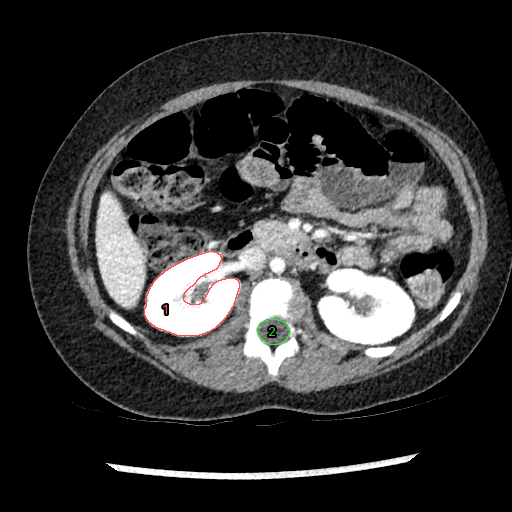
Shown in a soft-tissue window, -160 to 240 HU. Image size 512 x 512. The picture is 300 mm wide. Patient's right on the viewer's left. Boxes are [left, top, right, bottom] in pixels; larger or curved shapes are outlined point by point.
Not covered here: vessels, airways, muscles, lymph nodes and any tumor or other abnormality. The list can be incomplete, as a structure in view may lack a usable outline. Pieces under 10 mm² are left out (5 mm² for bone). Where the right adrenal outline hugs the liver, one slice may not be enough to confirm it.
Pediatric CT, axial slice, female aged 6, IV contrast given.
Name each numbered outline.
1: right kidney
2: vertebral canal
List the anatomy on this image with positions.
| Label | Position |
|---|---|
| Liver | outline 107,191 111,192 117,200 125,222 143,256 143,285 132,307 121,305 111,296 100,272 96,249 96,224 100,197 |
| Large bowel | outline 241,87 262,88 282,96 289,134 280,151 291,170 291,181 283,190 267,187 243,202 232,202 220,194 217,178 223,168 239,158 199,159 196,163 204,167 208,181 198,207 188,213 167,214 165,218 171,223 194,224 206,229 209,243 203,250 155,271 147,265 144,252 128,225 126,215 132,213 135,206 112,185 112,167 124,156 128,140 150,123 180,108; [366, 114, 384, 129]; [398, 249, 456, 308] |
| Right kidney | outline 208,251 220,254 218,267 201,276 184,293 183,299 190,304 198,304 214,282 235,278 239,282 239,288 226,317 210,331 185,336 170,333 148,322 144,315 145,298 153,281 171,266 |
| Duodenum | outline 247,227 249,227 261,240 277,246 285,246 298,243 302,241 306,236 309,238 310,242 309,245 294,260 290,260 279,253 267,251 253,244 246,247 233,257 225,257 220,251 222,243 230,235 |
| Pancreas | [252, 219, 304, 245] |
| Vertebral canal | [257, 319, 289, 344] |
| Small bowel | outline 303,91 337,101 380,139 390,128 403,128 419,137 426,153 422,182 448,191 446,214 455,235 447,244 437,249 407,250 393,262 370,269 348,265 322,273 313,260 298,270 298,258 315,244 379,247 398,231 394,227 380,225 354,228 282,210 280,201 295,178 282,149 291,133 286,108 294,96 |
| Left kidney | outline 342,268 384,276 396,283 414,304 414,316 409,327 391,339 373,344 349,341 332,333 320,314 318,303 323,297 339,296 352,310 363,316 373,313 380,306 376,298 356,288 341,292 331,290 327,284 327,276 |
| Bone | [110, 314, 135, 333]; outline 270,278 287,282 291,286 292,296 287,301 287,315 284,317 278,314 267,317 257,325 256,333 260,341 269,348 272,356 280,345 286,343 292,337 297,344 297,349 294,353 282,360 275,375 268,371 267,364 259,356 248,356 244,353 251,319 251,294 259,283; [366, 347, 394, 357]; [440, 293, 460, 320] |
| Body surface (skin) | outline 244,32 328,36 388,52 433,78 461,106 481,136 510,214 510,284 492,322 474,349 449,375 426,391 386,405 340,415 268,409 228,419 176,423 136,415 111,404 72,372 50,342 32,297 27,240 38,188 62,142 92,102 136,65 188,42 |